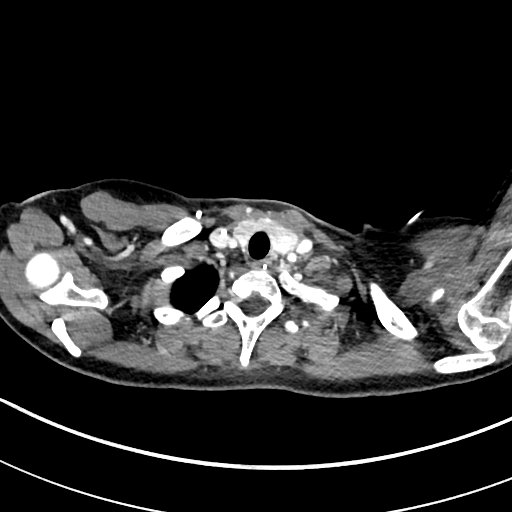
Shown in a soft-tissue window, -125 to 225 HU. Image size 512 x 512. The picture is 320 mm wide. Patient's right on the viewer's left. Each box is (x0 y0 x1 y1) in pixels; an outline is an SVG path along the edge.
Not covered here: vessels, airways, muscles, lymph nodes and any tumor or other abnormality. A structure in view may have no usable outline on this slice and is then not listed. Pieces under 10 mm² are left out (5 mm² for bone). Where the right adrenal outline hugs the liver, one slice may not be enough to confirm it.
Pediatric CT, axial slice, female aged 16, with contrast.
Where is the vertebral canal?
Outline M250 295H258L263 299L264 307L260 312L248 313L243 310L241 305L242 301L244 298Z.
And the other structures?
- Right lung: outline M204 266L212 268L217 275V284L213 294L198 309L194 311L189 312L177 307L172 301V290L174 285L187 272Z
- Esophagus: (251 258 275 270)
- Bone: outline M38 254L49 255L55 261L58 268L57 277L51 283L40 287L32 283L26 275V268L28 263Z; outline M67 272L71 274L73 283L80 289L100 290L107 299V304L105 307L100 308L91 305H69L63 303L50 304L44 301L40 297L41 294L57 285Z; outline M57 318H61L63 320L66 329L65 330L69 338L80 350L79 355H73L53 332L51 328L52 323Z; outline M161 307H170L179 311L182 315L174 323H162L154 314L155 310Z; outline M175 266H180L184 271L183 273L173 280L165 282L161 277L162 272L166 268Z; outline M185 217L191 218L199 223L201 227L198 233L188 240L175 245L164 244L162 242V236L164 232L170 226Z; (197 296 219 318); outline M262 270L275 281L280 293L282 309L260 332L251 350L249 360L244 366L240 361L242 337L236 322L228 313L225 314V322L214 327L204 325L203 320L211 314L223 310L227 301L233 303L249 318L262 314L272 303L257 290L253 289L243 298L231 290L234 282L244 274Z; outline M284 269L298 283L312 288H318L323 290L327 294L336 296L338 299L337 304L330 310H326L318 303L309 300H304L298 294L288 291L282 286L278 277L282 270Z; (286 321 297 332); outline M372 284L376 285L385 296L403 313L416 331V334L413 337L409 339L398 337L390 332L382 324L378 317L376 306L371 294Z; (432 289 443 300); outline M510 250L511 301L510 318L506 324L509 327L504 329L501 342L489 351L495 359L472 369L439 371L434 365L439 360L483 352L462 331L458 322V312L465 303L477 295Z
- Body surface (skin): outline M510 175L511 364L506 369L465 383L401 395L347 399L314 397L276 388L192 391L130 387L89 377L53 361L0 318L1 204L48 190L67 189L107 178H126L187 196L279 200L337 226L360 230L392 226L417 216L473 218L486 209Z